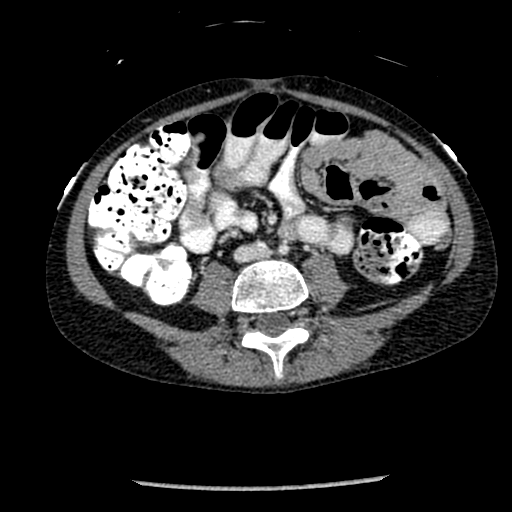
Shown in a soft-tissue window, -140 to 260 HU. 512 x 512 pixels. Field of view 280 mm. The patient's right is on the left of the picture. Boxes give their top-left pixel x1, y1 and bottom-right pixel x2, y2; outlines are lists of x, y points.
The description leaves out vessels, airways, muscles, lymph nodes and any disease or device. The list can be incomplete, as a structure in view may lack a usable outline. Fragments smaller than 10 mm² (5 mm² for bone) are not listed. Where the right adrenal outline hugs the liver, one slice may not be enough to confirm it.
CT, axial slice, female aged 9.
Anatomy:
Small intestine: outline [258, 91, 272, 92, 281, 100, 293, 98, 315, 108, 342, 111, 349, 119, 347, 138, 361, 137, 365, 130, 376, 129, 395, 138, 426, 161, 446, 196, 445, 209, 450, 225, 445, 238, 436, 244, 424, 245, 395, 217, 368, 211, 360, 205, 333, 205, 311, 195, 302, 185, 299, 153, 294, 166, 294, 182, 305, 203, 305, 211, 329, 223, 341, 213, 354, 216, 354, 243, 347, 254, 334, 253, 318, 243, 280, 236, 277, 231, 281, 206, 261, 186, 229, 192, 238, 206, 257, 216, 254, 233, 238, 227, 222, 229, 206, 253, 196, 253, 184, 246, 179, 239, 178, 220, 189, 198, 188, 186, 180, 171, 180, 165, 192, 148, 187, 121, 197, 113, 214, 113, 226, 121, 242, 99]
Large intestine: outline [177, 120, 185, 121, 191, 143, 186, 156, 175, 167, 185, 184, 187, 198, 180, 213, 170, 221, 168, 238, 158, 242, 139, 241, 135, 251, 149, 255, 170, 242, 178, 244, 185, 250, 191, 274, 181, 299, 171, 304, 156, 304, 122, 275, 108, 271, 99, 263, 92, 239, 100, 228, 88, 224, 87, 211, 94, 192, 104, 182, 119, 156, 133, 144, 146, 144, 152, 131]; outline [373, 215, 397, 220, 421, 246, 422, 257, 418, 268, 403, 281, 393, 284, 376, 283, 360, 274, 352, 261, 360, 226, 364, 219]
Bones: outline [271, 260, 285, 262, 297, 270, 308, 290, 307, 297, 297, 305, 286, 309, 253, 312, 235, 310, 231, 302, 233, 287, 238, 277, 249, 266, 257, 262]; outline [295, 327, 300, 327, 306, 330, 308, 336, 305, 341, 297, 343, 286, 352, 282, 360, 280, 377, 276, 375, 274, 370, 274, 363, 271, 356, 267, 352, 257, 348, 246, 347, 242, 345, 242, 339, 246, 333, 257, 331, 268, 337, 274, 338, 281, 335, 288, 329, 292, 329]
Skin surface: outline [293, 75, 323, 76, 365, 90, 406, 113, 453, 152, 483, 207, 495, 247, 495, 295, 481, 325, 455, 345, 407, 365, 310, 389, 272, 394, 216, 391, 144, 379, 110, 367, 74, 346, 60, 332, 50, 312, 45, 269, 48, 243, 60, 199, 84, 161, 126, 121, 175, 92, 224, 78, 271, 79]